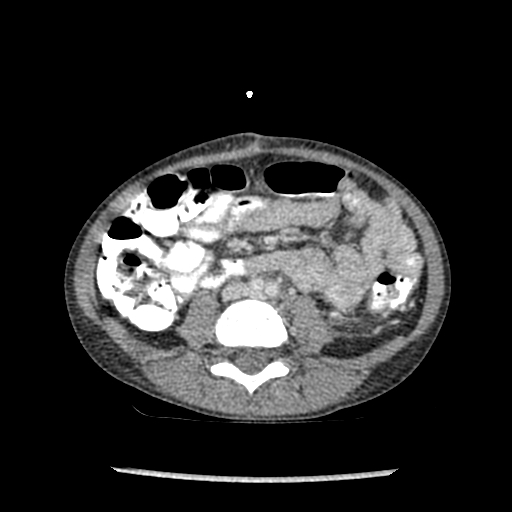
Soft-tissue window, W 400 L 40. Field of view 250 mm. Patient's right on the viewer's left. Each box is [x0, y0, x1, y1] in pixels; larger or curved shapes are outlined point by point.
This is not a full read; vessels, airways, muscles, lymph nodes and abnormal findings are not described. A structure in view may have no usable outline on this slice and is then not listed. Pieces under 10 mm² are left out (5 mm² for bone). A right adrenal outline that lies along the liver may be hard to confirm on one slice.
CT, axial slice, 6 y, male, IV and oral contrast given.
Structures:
Large bowel: outline 274,160 323,161 342,166 348,173 337,192 328,197 270,197 235,190 216,194 181,226 164,251 163,271 172,292 179,299 177,314 165,329 157,332 141,329 106,300 96,280 96,264 104,231 112,218 149,181 164,172 189,167; [364, 272, 418, 318]
Small bowel: outline 349,184 379,204 394,200 399,205 402,221 410,229 415,248 422,257 419,271 381,271 372,278 361,300 346,306 334,304 321,291 304,293 289,274 281,272 236,275 219,288 202,287 187,296 179,295 171,287 164,261 170,245 177,239 204,246 217,259 311,249 331,252 338,245 359,250 365,232 352,223 346,209 318,228 295,225 273,231 234,233 215,241 201,241 181,230 218,196 246,194 262,199 319,201 332,198
Bone: outline 222,362 227,362 236,367 241,372 248,375 255,375 259,373 267,365 274,362 279,362 285,366 288,369 288,371 283,376 268,378 250,392 243,384 233,378 223,375 216,375 212,372 211,367 215,364; outline 251,299 270,305 282,319 287,336 278,345 270,347 261,345 230,346 218,340 215,327 222,314 232,304
Body surface (skin): outline 244,132 322,142 372,162 398,180 425,207 447,253 451,276 449,303 437,336 421,362 388,391 311,421 236,423 195,413 147,395 113,377 94,361 82,346 66,305 64,274 68,256 90,215 111,192 135,174 181,150